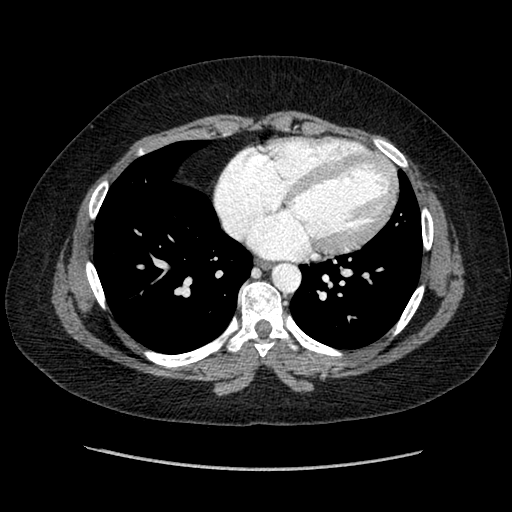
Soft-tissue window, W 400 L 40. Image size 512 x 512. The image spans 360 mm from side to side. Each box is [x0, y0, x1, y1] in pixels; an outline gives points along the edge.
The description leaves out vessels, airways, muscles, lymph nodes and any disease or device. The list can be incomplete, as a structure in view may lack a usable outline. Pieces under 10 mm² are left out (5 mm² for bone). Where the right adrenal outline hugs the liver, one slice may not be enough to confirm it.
Transverse CT slice, boy, 13 years old, with intravenous and oral contrast.
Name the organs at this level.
Right lung, heart, esophagus, spinal canal and left lung.
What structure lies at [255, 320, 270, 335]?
Spinal canal.
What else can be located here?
Right lung: outline 197,140 203,141 204,145 184,157 169,180 201,193 209,201 219,229 249,253 251,268 237,290 233,313 217,336 188,351 165,353 135,339 113,313 94,261 96,219 112,185 135,160 177,142 with a hole 132,227 136,227 142,236 137,236 with a hole 147,249 174,268 148,286 140,297 129,300 161,272 151,263 with a hole 136,263 144,263 146,268 138,270 134,266 with a hole 217,269 224,271 218,280 213,276 with a hole 187,275 194,278 192,295 189,298 174,296 171,291; about 104.0 cm² on this slice
Heart: outline 296,135 326,135 353,140 377,150 395,168 398,191 393,209 382,226 360,246 320,260 276,260 245,247 220,221 213,204 213,191 227,163 247,146; about 92.6 cm² on this slice
Esophagus: [254, 258, 273, 270]
Left lung: outline 401,172 409,182 419,210 421,259 415,287 395,322 375,340 360,347 334,347 323,343 300,327 290,309 290,303 302,283 301,267 329,262 335,266 341,256 346,256 350,262 354,258 352,255 392,217 400,199 with a hole 339,264 354,271 350,278 345,279 343,287 337,284 342,278 337,269 with a hole 380,265 386,269 383,272 374,272 373,270 with a hole 363,271 370,272 372,286 360,277 with a hole 324,272 330,276 334,287 328,291 328,298 321,302 315,290 324,287 319,277 with a hole 348,313 358,319 348,324 345,318; about 53.9 cm² on this slice
Skeleton: outline 88,263 90,263 93,266 97,274 103,292 103,306 99,303 94,295 88,281 86,273 86,265; outline 105,181 109,182 109,185 95,216 92,218 90,216 89,209 89,203 92,194 97,187; outline 218,339 221,342 221,344 215,351 209,353 201,359 180,366 169,367 161,365 151,360 146,354 147,352 153,352 157,354 170,356 184,354 197,350; [222, 318, 237, 336]; outline 256,282 268,284 279,294 282,327 287,333 287,337 270,337 269,335 272,330 271,324 266,319 259,319 254,324 257,337 248,338 234,351 229,348 234,347 231,345 231,339 242,328 241,293 246,286; [255, 343, 273, 356]; outline 288,316 307,336 333,349 340,354 328,355 316,352 303,346 287,327 286,320; outline 375,140 381,140 394,147 404,157 406,164 400,165 396,163 377,146; outline 420,287 423,287 423,292 417,307 406,324 397,333 395,333 397,325 406,306 415,291; [422, 210, 433, 248]
Outer skin contour: outline 238,56 301,56 337,62 366,72 395,89 429,116 481,171 495,196 510,242 510,294 493,348 467,380 411,409 368,419 326,425 202,427 146,421 82,401 58,386 22,353 12,332 4,291 16,255 22,214 43,173 94,117 140,82 181,66